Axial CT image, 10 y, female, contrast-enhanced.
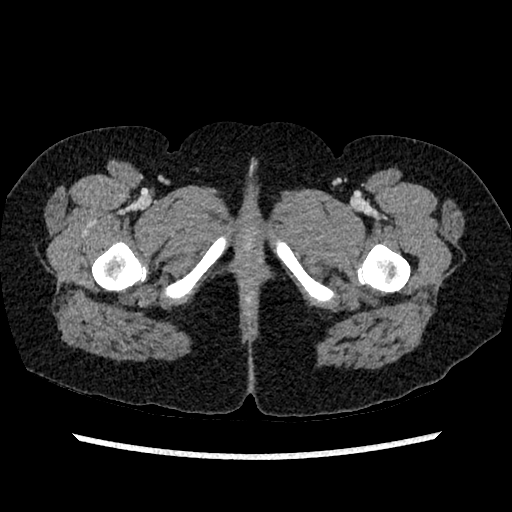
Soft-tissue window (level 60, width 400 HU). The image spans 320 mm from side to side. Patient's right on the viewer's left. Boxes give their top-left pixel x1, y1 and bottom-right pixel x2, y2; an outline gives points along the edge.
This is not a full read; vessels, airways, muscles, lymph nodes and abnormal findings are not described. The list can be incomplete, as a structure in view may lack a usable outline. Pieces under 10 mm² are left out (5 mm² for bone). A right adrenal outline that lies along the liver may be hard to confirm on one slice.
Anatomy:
| Label | Position |
|---|---|
| Right proximal femur | x1=91 y1=242 x2=146 y2=291; 7.4 cm² |
| Left proximal femur | x1=358 y1=244 x2=410 y2=291; 7.1 cm² |
| Other bones | outline [221, 237, 225, 240, 225, 245, 221, 253, 200, 276, 191, 289, 187, 293, 178, 298, 174, 298, 167, 295, 166, 288, 186, 276, 202, 259, 213, 243]; outline [278, 242, 283, 242, 290, 249, 304, 271, 312, 279, 328, 288, 333, 293, 329, 299, 324, 301, 318, 300, 309, 294, 301, 282, 278, 255] |
| Skin surface | outline [222, 121, 292, 123, 312, 131, 334, 149, 369, 135, 403, 136, 438, 146, 463, 161, 482, 181, 510, 222, 510, 297, 496, 333, 435, 383, 365, 409, 309, 417, 276, 417, 249, 402, 227, 413, 183, 413, 85, 395, 35, 375, 22, 358, 1, 297, 1, 214, 17, 181, 44, 151, 81, 132, 112, 126, 142, 126, 177, 143, 203, 126] |